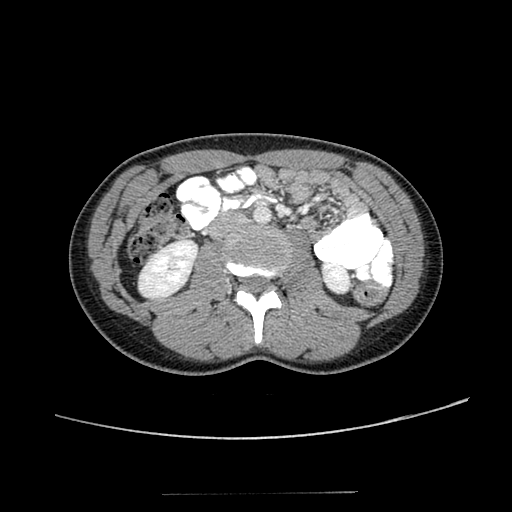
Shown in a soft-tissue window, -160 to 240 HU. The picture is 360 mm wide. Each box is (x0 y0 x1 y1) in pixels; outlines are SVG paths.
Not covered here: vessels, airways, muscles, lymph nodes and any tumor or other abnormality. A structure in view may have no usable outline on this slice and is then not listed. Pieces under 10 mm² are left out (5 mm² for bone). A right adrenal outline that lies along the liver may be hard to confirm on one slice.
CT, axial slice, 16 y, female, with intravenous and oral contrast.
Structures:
| Label | Position |
|---|---|
| Large bowel | outline M171 185L174 186V197L179 203L191 229V235L167 242L142 263L135 264L127 252V242L134 224L144 207Z; (354 280 387 306) |
| Right kidney | (137 239 197 298) |
| Small bowel | outline M245 163L298 170L317 169L343 181L369 207L374 222L391 243V285L370 278L360 279L340 261L320 259L316 255L300 225L301 218L313 216L321 231L338 223L346 211L344 204L327 186L318 187L305 200L293 203L281 188L266 189L253 185L245 191L269 194L278 199L277 203L262 200L248 207L228 208L204 227L194 228L176 194L178 186L194 176H223Z |
| Left kidney | (321 261 350 293) |
| Bone | (228 264 270 276); outline M240 290L252 295L256 301L264 294L272 290L276 293L281 302V305L279 307L268 308L265 311L262 325V337L261 341L258 343H256L254 339L255 332L251 313L241 304H239L236 300L237 293Z |
| Body surface (skin) | outline M238 132L303 136L363 150L393 167L424 200L441 240V280L424 320L396 350L371 363L338 373H304L269 361H250L218 373L182 375L155 369L128 357L110 344L89 320L72 286L68 252L75 222L92 193L117 166L138 153L187 138Z |